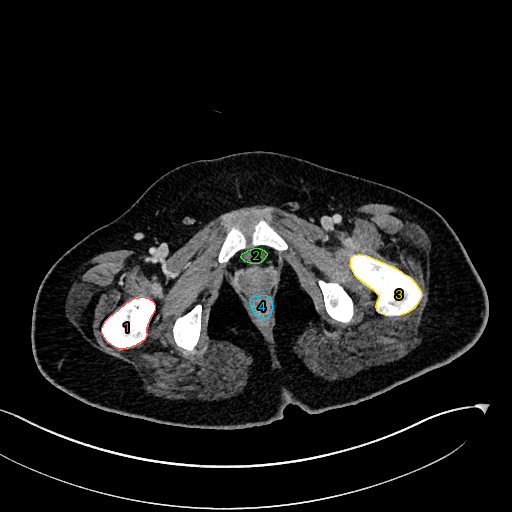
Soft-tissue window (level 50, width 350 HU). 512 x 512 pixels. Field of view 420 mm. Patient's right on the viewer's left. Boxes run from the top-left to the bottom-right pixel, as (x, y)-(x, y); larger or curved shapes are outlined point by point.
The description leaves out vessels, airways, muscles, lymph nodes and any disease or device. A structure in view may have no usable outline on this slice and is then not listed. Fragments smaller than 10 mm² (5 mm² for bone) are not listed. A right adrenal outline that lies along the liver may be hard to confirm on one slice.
Transverse CT slice, boy, 15 years old, contrast given.
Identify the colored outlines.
1: right proximal femur
2: urinary bladder
3: left proximal femur
4: rectum
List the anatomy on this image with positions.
The urinary bladder is at outline (253, 248) (260, 248) (267, 253) (265, 258) (259, 263) (250, 263) (244, 261) (240, 257) (242, 253). Rectum: outline (260, 295) (267, 295) (271, 298) (272, 301) (271, 313) (265, 319) (260, 318) (253, 312) (249, 302) (249, 299) (251, 297). Prostate at outline (250, 267) (269, 268) (273, 272) (273, 283) (268, 293) (246, 295) (242, 291) (238, 284) (237, 277) (243, 270). Right proximal femur at outline (138, 297) (149, 298) (155, 304) (155, 310) (146, 328) (147, 335) (144, 340) (131, 347) (114, 347) (103, 337) (101, 327) (104, 321) (121, 306) (131, 299). The left proximal femur is at outline (358, 254) (383, 262) (409, 276) (421, 291) (421, 297) (417, 304) (408, 312) (400, 315) (385, 315) (377, 311) (375, 306) (379, 296) (358, 279) (350, 267) (350, 258). Other bones at outline (198, 305) (201, 306) (200, 334) (196, 344) (192, 349) (187, 350) (176, 343) (173, 335) (174, 325) (178, 318) (189, 313); outline (232, 229) (237, 230) (242, 235) (244, 240) (244, 247) (237, 250) (226, 261) (220, 262) (218, 261) (218, 257) (222, 246); outline (260, 222) (264, 222) (272, 229) (284, 241) (287, 245) (287, 248) (279, 250) (273, 246) (266, 244) (255, 245) (253, 243) (254, 233) (256, 231) (256, 227); outline (320, 281) (327, 284) (336, 283) (348, 295) (353, 307) (352, 316) (348, 321) (344, 322) (336, 320) (327, 312) (324, 303) (324, 295) (319, 285). Skin surface at outline (243, 152) (283, 154) (376, 182) (412, 196) (440, 214) (461, 242) (487, 295) (487, 321) (474, 344) (452, 361) (358, 403) (318, 413) (292, 405) (270, 423) (240, 429) (179, 427) (112, 413) (89, 405) (53, 385) (38, 368) (31, 339) (34, 302) (51, 267) (78, 242) (120, 216) (168, 172) (191, 162).